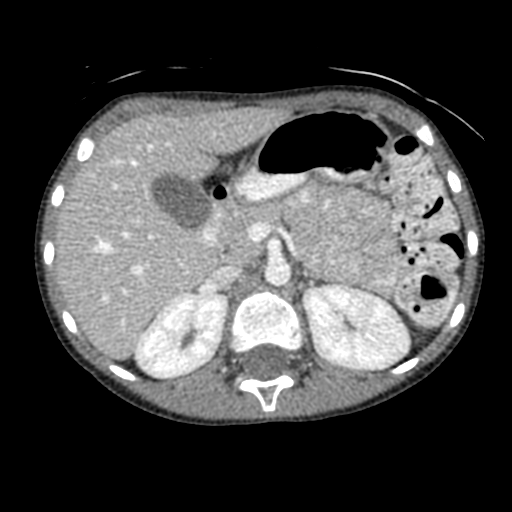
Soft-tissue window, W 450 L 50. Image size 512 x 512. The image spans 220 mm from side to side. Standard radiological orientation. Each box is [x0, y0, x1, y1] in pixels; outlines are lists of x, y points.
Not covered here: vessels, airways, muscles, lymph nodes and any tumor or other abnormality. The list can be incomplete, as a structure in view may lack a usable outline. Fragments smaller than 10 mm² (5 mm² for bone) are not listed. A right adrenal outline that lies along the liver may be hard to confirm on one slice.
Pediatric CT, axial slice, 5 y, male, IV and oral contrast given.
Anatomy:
Spinal canal: outline 262,345 277,346 283,349 287,356 287,366 285,370 282,373 269,379 262,379 253,375 244,366 244,357 246,354 254,348. The liver is at outline 239,107 285,109 290,114 258,137 213,156 199,176 191,179 165,173 156,177 150,186 153,202 166,216 217,249 222,260 219,270 171,295 139,332 127,356 116,358 107,355 97,349 83,331 66,302 56,272 57,227 70,188 102,140 123,124 143,118 202,114. Gallbladder: outline 166,176 182,178 200,189 209,205 209,216 205,222 195,228 187,227 159,206 154,198 153,190 156,182 160,178. Stomach at outline 319,110 366,114 389,131 391,143 379,171 367,181 356,184 314,175 291,191 268,201 243,203 238,200 232,192 233,186 263,137 290,118. The pancreas is at outline 272,202 279,203 283,207 283,213 279,218 253,221 245,227 248,237 261,247 257,257 244,263 228,263 224,258 218,239 218,226 222,218 233,210. The duodenum is at outline 216,182 222,182 225,185 229,195 234,202 234,205 225,212 219,219 216,227 216,243 213,244 202,236 201,231 210,219 212,213 212,204 209,196 209,191 211,186. Small intestine at outline 312,178 368,189 387,202 389,230 398,251 396,280 389,298 357,285 319,281 301,260 287,224 284,200. Large intestine at outline 404,130 422,144 436,165 462,224 465,253 459,292 448,317 434,331 423,330 409,322 399,311 394,298 400,247 391,226 392,207 382,195 378,179 396,134. Right kidney: outline 205,283 213,284 219,293 228,297 224,328 215,354 205,365 185,375 167,379 149,376 135,360 141,334 173,297 184,292 196,295 198,288. The left kidney is at outline 326,284 365,290 386,301 409,334 411,346 408,353 392,365 377,370 341,366 322,357 312,341 302,296 307,288. Skeleton: [44, 242, 54, 264]; [51, 185, 64, 206]; [62, 311, 76, 332]; [77, 138, 93, 161]; [109, 365, 135, 380]; outline 266,291 287,302 295,312 300,331 299,346 289,349 274,343 263,342 248,349 237,351 233,345 235,336 232,331 236,311 248,297; outline 282,375 287,375 290,377 293,383 289,387 285,387 280,390 276,397 275,408 271,411 265,411 259,399 253,393 245,391 241,389 239,386 246,379 268,381 273,380; [392, 358, 418, 373]; [416, 125, 433, 145]; [447, 171, 460, 192]; [450, 303, 464, 326]; [467, 231, 477, 254]. Outer skin contour at outline 336,83 376,86 417,106 439,129 470,183 483,226 483,272 473,315 458,343 432,372 401,393 360,411 318,420 245,425 191,424 155,415 114,394 84,369 61,343 46,313 36,276 34,240 40,203 54,169 76,134 102,106 131,92 260,92.